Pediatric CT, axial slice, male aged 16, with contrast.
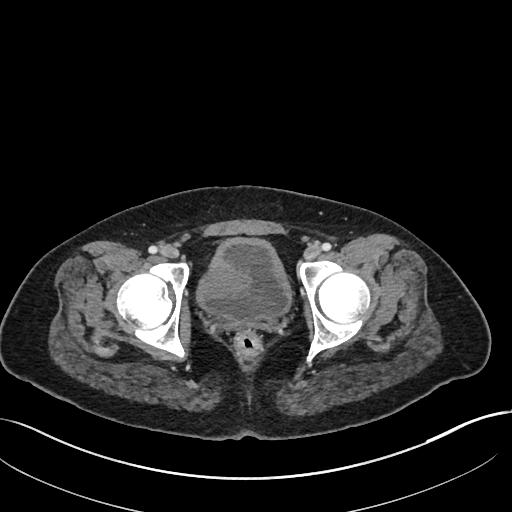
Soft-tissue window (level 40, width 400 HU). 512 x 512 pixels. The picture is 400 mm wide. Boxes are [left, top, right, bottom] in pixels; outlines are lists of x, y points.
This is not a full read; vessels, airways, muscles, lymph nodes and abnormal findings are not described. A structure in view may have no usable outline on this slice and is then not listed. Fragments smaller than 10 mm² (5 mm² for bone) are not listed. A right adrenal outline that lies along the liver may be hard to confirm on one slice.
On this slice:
- Right femoral head: [117, 274, 171, 329]
- Urinary bladder: outline 232,237 263,239 274,249 291,296 289,307 280,316 243,321 213,315 199,306 196,285 219,245
- Rectum: [233, 330, 261, 359]
- Left femoral head: [320, 273, 369, 322]
- Other bones: outline 159,263 184,263 188,267 187,281 181,292 177,320 177,336 183,348 182,356 146,343 135,334 137,329 148,330 160,324 165,325 174,312 176,306 176,294 173,284 169,280 159,278 149,271 150,268; outline 324,260 337,264 341,268 341,271 328,278 324,278 316,286 313,300 317,310 331,322 349,323 358,318 361,321 361,325 359,329 345,341 320,350 308,360 314,336 314,314 308,294 300,277 299,269 305,262
- Skin surface: outline 244,184 290,190 350,204 384,216 408,230 451,267 481,309 491,339 485,364 476,373 451,381 378,421 327,435 286,441 257,437 206,441 130,427 83,411 1,367 1,316 26,275 45,254 97,222 133,206 194,188